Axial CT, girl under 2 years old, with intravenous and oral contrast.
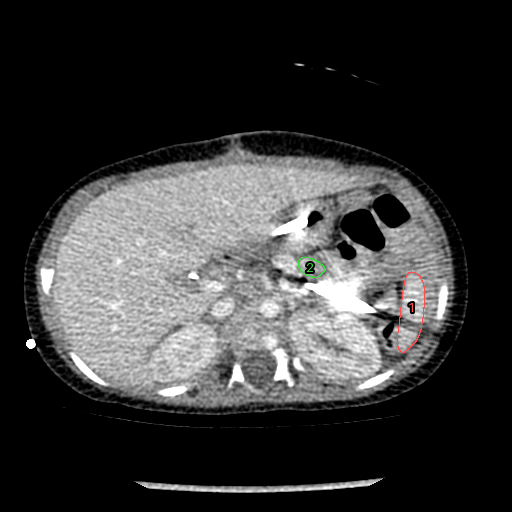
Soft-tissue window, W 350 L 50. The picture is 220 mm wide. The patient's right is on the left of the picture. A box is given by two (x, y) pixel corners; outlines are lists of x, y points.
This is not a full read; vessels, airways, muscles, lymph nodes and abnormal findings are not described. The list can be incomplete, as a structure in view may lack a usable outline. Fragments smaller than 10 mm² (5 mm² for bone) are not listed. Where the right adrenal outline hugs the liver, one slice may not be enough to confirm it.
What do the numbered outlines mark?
1: spleen
2: pancreas
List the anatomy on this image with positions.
Liver: outline (230, 164) (335, 168) (371, 174) (379, 180) (334, 194) (296, 200) (239, 247) (184, 271) (178, 282) (184, 288) (207, 295) (210, 304) (203, 315) (178, 326) (151, 349) (145, 362) (145, 375) (154, 385) (133, 388) (102, 377) (71, 348) (54, 312) (54, 265) (69, 227) (93, 199) (106, 191)
Right kidney: outline (198, 322) (211, 325) (217, 333) (216, 349) (208, 364) (198, 373) (185, 379) (173, 382) (152, 380) (148, 376) (146, 368) (148, 358) (154, 348) (175, 330)
Duodenum: outline (233, 251) (235, 251) (236, 256) (243, 262) (235, 269) (228, 272) (216, 273) (206, 271) (200, 268) (201, 264)
Stomach: outline (321, 197) (331, 198) (336, 209) (335, 230) (326, 242) (302, 254) (285, 253) (259, 260) (245, 260) (238, 256) (238, 250) (287, 207) (300, 200)
Spinal canal: outline (255, 349) (262, 349) (266, 351) (276, 360) (278, 365) (275, 374) (270, 379) (261, 384) (254, 383) (245, 377) (240, 368) (240, 364) (244, 357) (250, 351)
Small intestine: outline (388, 190) (398, 193) (408, 203) (431, 243) (436, 294) (429, 319) (426, 284) (423, 276) (414, 269) (408, 269) (402, 279) (397, 322) (383, 319) (373, 325) (349, 310) (327, 315) (277, 283) (282, 271) (319, 278) (327, 267) (309, 254) (334, 244) (341, 214) (371, 205) (379, 193)
Left kidney: outline (308, 308) (315, 309) (330, 319) (348, 312) (368, 326) (377, 339) (381, 353) (378, 371) (360, 381) (345, 381) (324, 375) (306, 364) (290, 344) (287, 327) (293, 312)
Pancreas: (298, 257)-(325, 277)
Large intestine: outline (359, 188) (370, 189) (374, 193) (373, 200) (367, 205) (359, 205) (343, 211) (338, 211) (336, 195); outline (384, 321) (393, 322) (396, 325) (395, 348) (398, 353) (397, 356) (387, 354) (382, 348) (378, 338) (376, 326)
Spleen: outline (411, 271) (417, 273) (423, 282) (423, 317) (421, 329) (416, 341) (407, 350) (401, 352) (397, 346) (397, 332) (402, 290) (405, 277) (407, 273)
Skeleton: (41, 268)-(53, 292); outline (72, 353) (104, 382) (102, 384) (99, 383) (86, 375) (73, 360) (71, 355); (159, 385)-(186, 396); (230, 365)-(243, 383); (266, 336)-(275, 347); (273, 349)-(292, 385); (294, 358)-(302, 369); (359, 370)-(392, 388); (437, 285)-(447, 318)
Outer skin contour: outline (260, 130) (302, 132) (372, 150) (408, 168) (443, 202) (463, 243) (468, 296) (461, 329) (442, 363) (426, 380) (397, 397) (374, 405) (332, 411) (174, 415) (102, 403) (73, 390) (36, 352) (26, 322) (24, 265) (32, 237) (48, 209) (80, 178) (112, 162) (171, 144)